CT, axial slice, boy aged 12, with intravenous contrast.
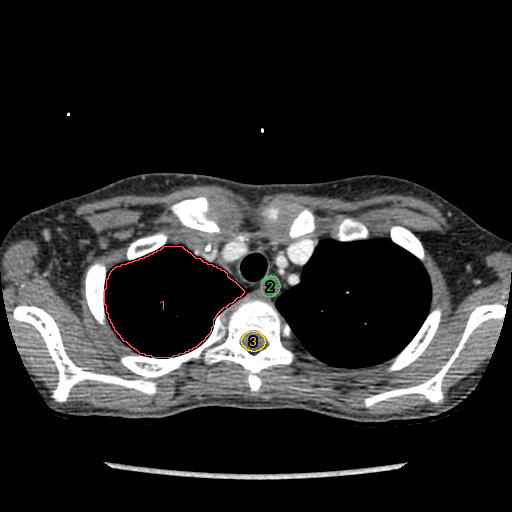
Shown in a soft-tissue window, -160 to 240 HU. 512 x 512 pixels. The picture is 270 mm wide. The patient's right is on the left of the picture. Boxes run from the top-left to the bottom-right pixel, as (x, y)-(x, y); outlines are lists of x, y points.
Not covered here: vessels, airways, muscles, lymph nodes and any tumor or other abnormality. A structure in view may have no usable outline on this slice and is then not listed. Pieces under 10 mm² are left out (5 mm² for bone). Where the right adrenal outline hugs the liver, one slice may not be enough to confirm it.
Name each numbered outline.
1: right lung
2: esophagus
3: spinal canal
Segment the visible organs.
Spinal canal at (241, 331)-(265, 351). Right lung: outline (163, 246) (182, 246) (196, 258) (224, 270) (244, 293) (216, 315) (210, 333) (196, 347) (172, 357) (152, 357) (139, 353) (114, 330) (104, 304) (104, 289) (114, 267) (143, 258). Left lung: outline (324, 240) (387, 240) (415, 257) (423, 267) (431, 290) (427, 313) (407, 344) (388, 359) (362, 367) (330, 365) (304, 346) (280, 312) (280, 297) (302, 281) (304, 267). The esophagus is at (261, 275)-(280, 296). Skeleton: outline (19, 306) (36, 307) (43, 310) (53, 319) (65, 354) (76, 367) (93, 374) (113, 376) (128, 381) (141, 380) (150, 382) (154, 385) (154, 392) (147, 393) (121, 384) (83, 379) (73, 384) (66, 398) (63, 401) (59, 401) (54, 397) (54, 392) (60, 380) (59, 370) (40, 332) (31, 323) (17, 320) (14, 317) (14, 310); (86, 265)-(105, 322); outline (218, 317) (220, 325) (217, 329) (216, 334) (220, 337) (203, 348) (196, 357) (190, 357) (185, 361) (181, 362) (174, 369) (164, 374) (153, 377) (146, 377) (131, 370) (122, 361) (123, 358) (128, 356) (142, 356) (153, 359) (169, 359) (188, 354) (200, 347) (209, 338); outline (160, 234) (165, 237) (165, 241) (162, 245) (142, 255) (133, 258) (128, 257) (127, 252) (132, 244) (138, 240); outline (197, 198) (205, 199) (207, 203) (207, 209) (203, 212) (203, 216) (206, 220) (212, 221) (217, 226) (218, 231) (203, 231) (200, 229) (187, 226) (182, 222) (175, 212) (173, 208) (175, 205) (185, 200) (194, 200); outline (255, 301) (268, 305) (276, 314) (279, 323) (279, 342) (291, 354) (289, 363) (272, 364) (257, 372) (252, 372) (240, 363) (227, 359) (208, 363) (205, 359) (206, 352) (226, 341) (234, 313) (244, 304) with a hole (250, 329) (261, 332) (270, 344) (255, 356) (250, 355) (239, 344) (240, 336); (248, 375)-(260, 390); (291, 211)-(314, 235); (338, 220)-(366, 240); outline (497, 304) (502, 305) (504, 308) (502, 317) (484, 320) (473, 329) (441, 379) (440, 391) (442, 397) (440, 399) (432, 401) (422, 393) (406, 393) (376, 401) (371, 405) (366, 405) (366, 399) (368, 398) (393, 390) (407, 389) (418, 386) (434, 377) (454, 354) (461, 341) (472, 312) (477, 307) (483, 305); outline (394, 227) (400, 227) (407, 230) (418, 240) (423, 250) (422, 257) (419, 257) (392, 239) (391, 230); outline (435, 311) (439, 312) (439, 321) (432, 338) (424, 350) (407, 365) (399, 369) (392, 369) (391, 368) (397, 358) (413, 340) (427, 318). Outer skin contour at outline (148, 173) (201, 174) (252, 184) (323, 182) (361, 175) (391, 176) (435, 192) (488, 230) (510, 239) (510, 302) (477, 383) (460, 403) (444, 413) (378, 423) (342, 420) (299, 409) (208, 407) (152, 419) (77, 417) (56, 411) (30, 376) (1, 301) (1, 237) (31, 212) (118, 180).